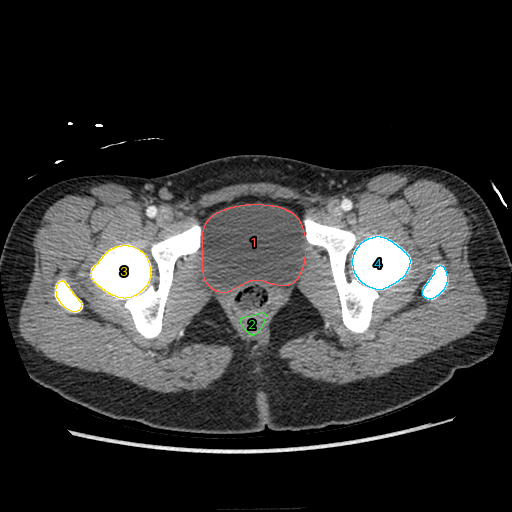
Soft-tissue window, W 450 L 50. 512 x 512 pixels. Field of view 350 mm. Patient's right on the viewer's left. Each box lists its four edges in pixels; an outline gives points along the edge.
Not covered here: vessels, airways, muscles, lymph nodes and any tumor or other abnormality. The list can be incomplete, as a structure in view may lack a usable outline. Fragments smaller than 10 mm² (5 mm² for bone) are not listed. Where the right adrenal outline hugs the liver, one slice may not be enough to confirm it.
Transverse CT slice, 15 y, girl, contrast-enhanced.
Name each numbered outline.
1: urinary bladder
2: rectum
3: right proximal femur
4: left proximal femur
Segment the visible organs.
- Right proximal femur: outline (61, 280) (66, 283) (81, 302) (82, 304) (79, 310) (71, 311) (65, 308) (56, 297) (55, 288) (57, 283); outline (121, 245) (133, 246) (142, 251) (147, 257) (150, 266) (150, 278) (147, 285) (136, 295) (125, 298) (117, 297) (102, 289) (93, 281) (90, 273) (94, 265) (108, 250)
- Urinary bladder: outline (246, 204) (278, 206) (299, 219) (305, 235) (304, 264) (298, 278) (288, 285) (251, 280) (230, 291) (219, 292) (212, 289) (203, 277) (202, 231) (206, 221) (216, 212)
- Uterus and cervix: outline (251, 282) (259, 282) (264, 284) (271, 293) (270, 301) (264, 308) (259, 311) (248, 314) (238, 313) (232, 308) (232, 295) (239, 288)
- Rectum: outline (261, 312) (266, 314) (264, 322) (259, 331) (252, 335) (243, 328) (240, 323) (240, 318)
- Left proximal femur: outline (375, 236) (384, 237) (392, 241) (406, 252) (410, 259) (405, 275) (383, 289) (375, 289) (362, 283) (354, 273) (352, 265) (353, 254) (359, 244); outline (439, 265) (443, 266) (446, 271) (446, 285) (444, 289) (435, 297) (430, 299) (426, 298) (422, 295) (422, 290) (434, 273) (435, 268)
- Other bones: outline (194, 225) (200, 228) (199, 247) (193, 253) (181, 255) (176, 259) (173, 265) (172, 282) (162, 314) (161, 331) (155, 337) (147, 338) (136, 329) (132, 315) (124, 306) (126, 300) (139, 294) (149, 284) (155, 291) (158, 289) (159, 270) (151, 251) (153, 245) (188, 230); outline (307, 219) (351, 232) (356, 238) (345, 258) (344, 275) (346, 281) (349, 284) (356, 278) (365, 286) (374, 289) (378, 294) (372, 305) (372, 316) (369, 324) (362, 332) (350, 330) (343, 322) (339, 294) (331, 271) (330, 256) (323, 246) (311, 244) (307, 240) (304, 222)
- Skin surface: outline (248, 154) (278, 156) (337, 170) (365, 170) (398, 164) (428, 166) (449, 172) (467, 183) (487, 205) (511, 259) (510, 296) (490, 353) (479, 363) (458, 372) (431, 395) (398, 411) (357, 425) (306, 431) (261, 431) (248, 435) (192, 435) (161, 431) (106, 417) (40, 386) (30, 375) (20, 354) (1, 295) (1, 245) (21, 210) (46, 188) (72, 178) (101, 175) (156, 178) (211, 160)